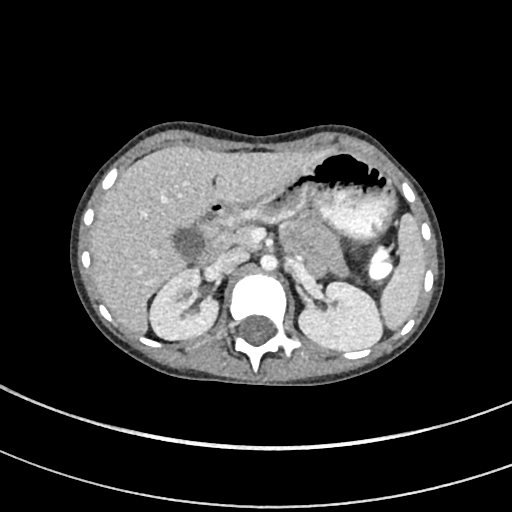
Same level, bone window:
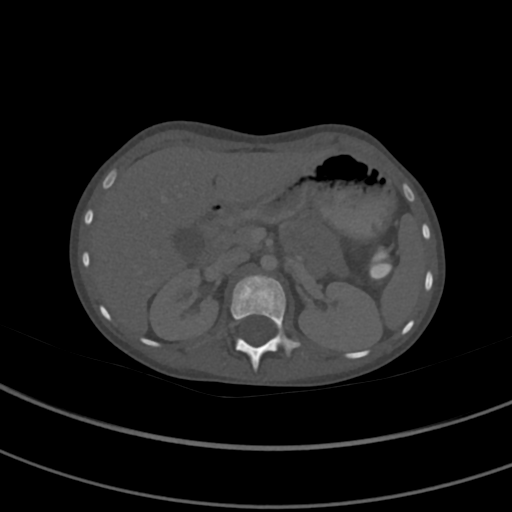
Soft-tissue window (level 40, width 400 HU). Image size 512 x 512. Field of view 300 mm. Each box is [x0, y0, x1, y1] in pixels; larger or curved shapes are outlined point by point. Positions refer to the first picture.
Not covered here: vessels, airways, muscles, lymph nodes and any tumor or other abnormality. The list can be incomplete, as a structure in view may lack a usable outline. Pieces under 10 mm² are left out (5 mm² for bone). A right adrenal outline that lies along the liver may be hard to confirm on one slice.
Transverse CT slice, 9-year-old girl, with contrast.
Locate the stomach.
Outline 336,150 346,150 371,162 393,184 398,209 389,229 380,239 364,245 348,243 312,206 304,206 273,225 238,224 234,220 232,204 244,205 261,198.
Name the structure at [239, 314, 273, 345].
Spinal canal.
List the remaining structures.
Liver: outline 171,146 216,152 332,150 258,197 242,203 214,199 193,221 171,228 166,236 169,245 186,265 147,298 147,328 143,334 136,335 119,323 96,285 90,268 91,228 102,200 116,179 138,160
Right kidney: outline 187,268 196,270 201,278 197,296 188,310 191,313 197,313 199,303 205,298 212,298 218,303 218,312 210,328 202,334 181,340 164,339 158,336 152,327 149,318 150,309 160,289
Gallbladder: [169, 225, 205, 260]
Duodenum: outline 218,201 223,202 230,207 231,217 235,225 225,228 212,238 213,247 221,253 209,264 199,267 195,265 194,260 206,248 207,241 204,231 196,223 196,221 206,213 213,202
Pancreas: [214, 225, 261, 252]
Small intestine: outline 305,208 313,209 339,238 349,272 345,278 340,279 328,273 321,279 315,279 303,262 293,258 283,249 278,234 278,225
Left kidney: outline 334,282 344,282 354,286 375,302 381,320 382,334 370,347 356,351 333,350 312,341 300,328 298,318 305,308 314,307 324,311 328,308 325,291 328,285
Large intestine: [366, 241, 395, 287]
Spleen: outline 406,212 412,215 421,236 425,258 424,274 419,295 410,314 398,328 388,329 382,318 380,300 382,291 400,261 398,232 400,217
Bones: [82, 252, 89, 267]; [84, 209, 93, 224]; [99, 305, 111, 320]; [102, 169, 116, 189]; [140, 337, 159, 347]; outline 256,274 272,277 281,285 285,296 282,330 288,339 298,341 300,344 294,347 288,355 280,344 275,351 265,351 260,356 258,366 254,370 250,357 245,352 235,348 236,340 241,338 250,345 257,347 274,337 278,333 278,328 271,319 261,314 253,313 236,320 232,315 230,306 235,285 246,276; [344, 349, 369, 359]; [401, 320, 414, 334]; [402, 183, 414, 201]; [421, 223, 430, 239]; [424, 270, 433, 291]
Skin surface: outline 174,121 198,122 256,135 337,124 356,128 374,138 422,188 441,234 444,257 441,295 418,337 399,355 371,371 319,385 254,385 175,377 145,365 115,345 91,319 76,291 70,265 74,214 88,184 107,160 142,131